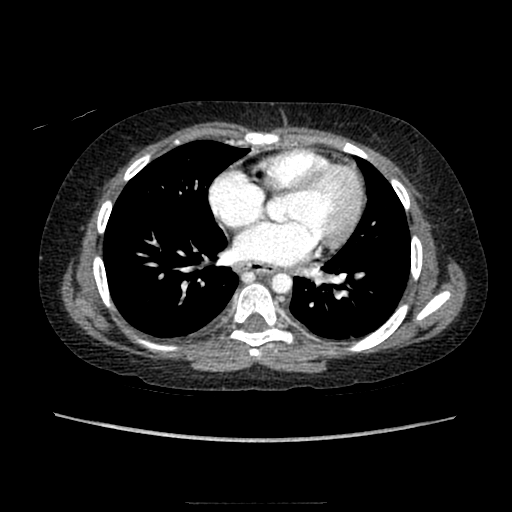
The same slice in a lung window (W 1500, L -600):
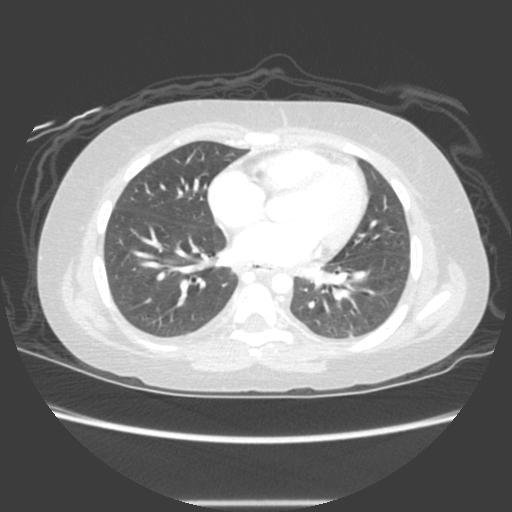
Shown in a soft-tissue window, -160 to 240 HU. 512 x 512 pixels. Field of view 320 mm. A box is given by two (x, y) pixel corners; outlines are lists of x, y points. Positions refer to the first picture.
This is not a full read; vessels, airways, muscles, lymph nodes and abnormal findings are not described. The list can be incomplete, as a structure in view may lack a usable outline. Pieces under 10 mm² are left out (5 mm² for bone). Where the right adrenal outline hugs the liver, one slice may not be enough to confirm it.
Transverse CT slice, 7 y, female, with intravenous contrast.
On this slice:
The right lung is at outline (196, 140) (212, 140) (244, 148) (247, 152) (221, 171) (207, 189) (207, 202) (225, 237) (225, 246) (213, 259) (202, 254) (198, 263) (176, 269) (189, 273) (210, 265) (225, 266) (231, 269) (238, 281) (223, 309) (206, 324) (184, 335) (158, 337) (129, 323) (114, 303) (104, 265) (104, 234) (114, 204) (126, 184) (155, 159) with a hole (153, 236) (159, 244) (156, 247) (146, 241) with a hole (184, 279) (189, 283) (183, 299) (179, 285); area 73.7 cm². Heart at outline (278, 146) (309, 146) (339, 152) (355, 163) (363, 177) (366, 197) (361, 216) (345, 243) (321, 261) (296, 265) (251, 255) (226, 237) (210, 206) (210, 186) (222, 171) (252, 152); area 57.9 cm². Vertebral canal: (244, 316)-(265, 331). The esophagus is at (244, 261)-(276, 275); area 1.3 cm². Left lung: outline (359, 158) (383, 176) (403, 207) (409, 230) (409, 273) (397, 305) (378, 327) (363, 335) (335, 339) (311, 331) (293, 315) (290, 302) (296, 277) (305, 278) (317, 287) (333, 285) (333, 296) (337, 300) (347, 298) (350, 293) (347, 273) (330, 273) (323, 267) (349, 239) (368, 202) (364, 175) (357, 162) with a hole (356, 271) (366, 274) (356, 281) (353, 279); area 41.8 cm². The bone is at outline (96, 258) (99, 258) (103, 264) (108, 291) (108, 305) (104, 302) (94, 277) (93, 264); (97, 202)-(111, 232); outline (145, 156) (148, 157) (147, 162) (134, 175) (128, 179) (125, 179) (124, 176) (128, 168) (134, 162); (149, 344)-(165, 349); (231, 329)-(292, 345); (235, 284)-(275, 324); (246, 133)-(277, 144); (250, 349)-(259, 355); (344, 143)-(366, 157); outline (401, 307) (405, 307) (405, 314) (392, 333) (374, 346) (360, 350) (353, 349) (360, 342) (378, 330); outline (393, 180) (400, 183) (405, 189) (409, 198) (409, 206) (407, 208) (404, 206) (394, 189) (392, 185); (411, 237)-(422, 278); outline (446, 291) (449, 293) (448, 298) (435, 310) (421, 319) (418, 319) (418, 315) (429, 302) (436, 296). The body surface (skin) is at outline (194, 100) (351, 104) (394, 116) (418, 130) (439, 151) (459, 181) (485, 256) (485, 304) (469, 335) (451, 352) (424, 367) (385, 381) (340, 389) (229, 392) (167, 389) (104, 371) (77, 357) (51, 326) (38, 285) (40, 242) (54, 198) (72, 165) (105, 130) (144, 110).